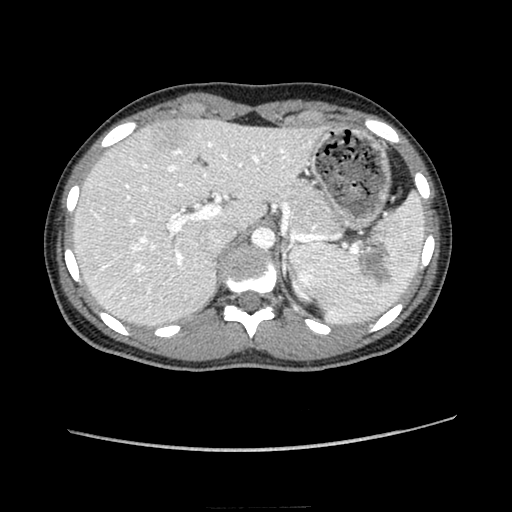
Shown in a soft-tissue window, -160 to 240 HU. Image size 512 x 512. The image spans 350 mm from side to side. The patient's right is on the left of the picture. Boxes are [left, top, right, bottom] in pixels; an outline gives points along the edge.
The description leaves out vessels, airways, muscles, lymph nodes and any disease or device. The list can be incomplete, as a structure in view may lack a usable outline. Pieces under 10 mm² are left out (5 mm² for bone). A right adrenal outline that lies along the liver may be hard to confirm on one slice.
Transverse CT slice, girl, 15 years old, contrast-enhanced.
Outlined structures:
| Structure | Location |
|---|---|
| Vertebral canal | outline 247,290 255,291 260,297 260,303 254,309 245,309 239,305 238,298 240,294 |
| Liver | outline 170,119 203,119 262,128 328,127 317,139 300,172 266,197 266,211 219,251 215,261 216,284 209,298 194,311 172,321 137,324 107,311 89,291 75,254 74,219 83,185 96,162 114,145 138,130; area 152.0 cm² |
| Spleen | outline 412,191 421,203 423,238 409,283 390,305 372,317 348,323 328,321 292,268 290,250 297,245 325,243 351,253 363,252 370,244 371,230 395,211; area 44.4 cm² |
| Stomach | outline 339,127 356,129 373,137 382,146 390,168 389,189 381,211 372,222 359,229 353,229 342,221 311,168 312,155 323,135; area 27.6 cm² |
| Pancreas | outline 296,180 308,181 325,195 339,218 344,228 343,231 332,234 312,235 300,234 292,230 289,218 290,205 284,200 271,201 268,198 280,187; area 11.6 cm² |
| Left adrenal | outline 281,244 284,247 286,259 294,274 295,277 293,279 290,278 288,271 286,269 285,275 287,280 283,278 281,272; area 1.2 cm² |
| Left kidney | outline 294,280 297,280 309,295 311,298 310,303 302,302 295,295 292,287 292,283; area 1.2 cm² |
| Bone | outline 68,249 74,255 78,266 78,280 75,280 72,277 65,262 65,252; outline 74,186 78,187 79,193 75,207 70,211 66,205 66,202 69,191; outline 103,312 115,318 125,328 128,333 127,335 121,334 108,326 101,318 100,314; outline 132,122 135,126 129,134 111,145 102,145 103,139 114,128 122,124; outline 169,325 179,326 178,331 168,337 156,335 155,331 158,328; outline 226,306 234,306 249,315 252,315 261,309 270,307 274,316 271,319 262,320 258,324 253,335 250,336 241,322 224,319 224,310; outline 268,264 271,264 276,272 275,283 268,292 259,292 252,289 236,292 233,291 227,284 227,280 229,278 235,282 240,282 250,278 259,278 265,274 264,272 268,270; outline 307,319 312,319 314,321 324,324 330,330 326,334 319,334 310,329 305,322; outline 368,120 374,120 389,126 397,134 398,140 396,142 390,141 373,132 366,125 366,122; outline 399,304 402,307 393,320 387,325 377,330 371,330 376,322 386,312; outline 417,173 420,173 428,183 430,192 426,198 423,197 418,191 415,183 415,175; outline 429,236 431,236 434,240 434,249 430,260 426,265 424,265 421,260 421,253 424,243 |
| Body surface (skin) | outline 196,82 314,82 338,86 381,106 421,146 433,164 445,194 451,221 451,251 433,308 404,343 375,357 317,371 252,367 179,371 102,351 71,329 54,297 44,257 46,217 64,169 93,132 126,105 164,88 |